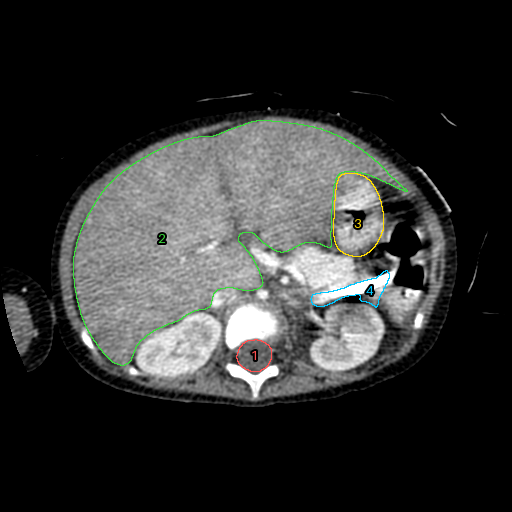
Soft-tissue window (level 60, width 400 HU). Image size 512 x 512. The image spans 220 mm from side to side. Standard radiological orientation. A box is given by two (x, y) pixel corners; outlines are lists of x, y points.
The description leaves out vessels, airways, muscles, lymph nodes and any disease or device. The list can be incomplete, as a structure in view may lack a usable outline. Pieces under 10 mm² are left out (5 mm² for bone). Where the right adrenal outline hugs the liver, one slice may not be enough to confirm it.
Axial CT image, female under 2 years old, IV and oral contrast given.
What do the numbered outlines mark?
1: spinal canal
2: liver
3: stomach
4: small intestine
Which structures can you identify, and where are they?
- Spinal canal: (236, 339)-(271, 371)
- Liver: outline (256, 120) (303, 124) (336, 134) (371, 156) (407, 191) (364, 173) (340, 173) (333, 187) (330, 247) (305, 242) (280, 252) (251, 232) (241, 233) (238, 240) (252, 256) (262, 285) (253, 290) (218, 289) (209, 307) (195, 310) (148, 334) (136, 346) (128, 363) (112, 362) (88, 332) (74, 287) (74, 251) (92, 206) (118, 174) (148, 154) (183, 139) (212, 136)
- Stomach: outline (344, 173) (357, 173) (369, 179) (381, 201) (383, 230) (375, 246) (361, 256) (343, 253) (337, 248) (334, 241) (335, 189) (338, 177)
- Pancreas: outline (305, 245) (317, 245) (330, 254) (349, 256) (366, 262) (373, 269) (374, 275) (334, 289) (312, 291) (304, 274) (294, 265) (282, 260) (284, 255)
- Small intestine: outline (385, 270) (387, 270) (389, 273) (389, 278) (379, 297) (376, 307) (368, 302) (361, 301) (358, 294) (342, 297) (324, 306) (316, 306) (311, 302) (310, 299) (312, 294) (336, 290) (356, 282) (375, 278)
- Large intestine: outline (397, 198) (404, 198) (410, 203) (427, 244) (425, 286) (409, 323) (403, 329) (395, 329) (382, 314) (381, 298) (392, 273) (374, 260) (375, 251) (388, 234) (387, 205)
- Right kidney: outline (200, 312) (211, 315) (221, 326) (215, 349) (200, 367) (176, 377) (153, 376) (140, 369) (135, 361) (136, 352) (149, 336) (180, 322) (191, 314)
- Left kidney: outline (339, 303) (364, 303) (371, 306) (381, 317) (385, 331) (377, 351) (370, 358) (347, 370) (331, 371) (315, 364) (310, 357) (309, 349) (312, 342) (324, 331) (325, 310)
- Skeleton: (82, 331)-(93, 347); (226, 306)-(276, 348); outline (228, 364) (237, 365) (253, 375) (257, 375) (267, 367) (274, 365) (277, 368) (278, 372) (276, 375) (267, 377) (261, 383) (257, 390) (257, 394) (254, 396) (250, 384) (241, 377) (236, 377) (232, 375) (227, 368)
- Outer skin contour: outline (274, 106) (324, 110) (360, 124) (424, 172) (443, 196) (455, 233) (457, 274) (445, 321) (426, 354) (404, 372) (352, 393) (316, 401) (251, 407) (169, 401) (122, 391) (94, 378) (60, 350) (36, 362) (27, 360) (16, 344) (1, 304) (1, 272) (17, 271) (40, 276) (46, 271) (60, 215) (88, 173) (116, 148) (155, 128) (203, 114)